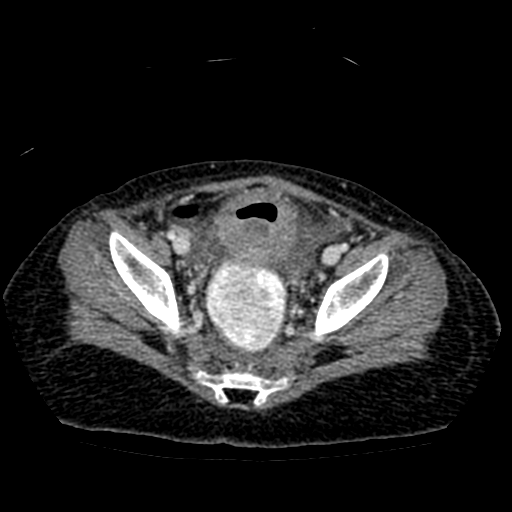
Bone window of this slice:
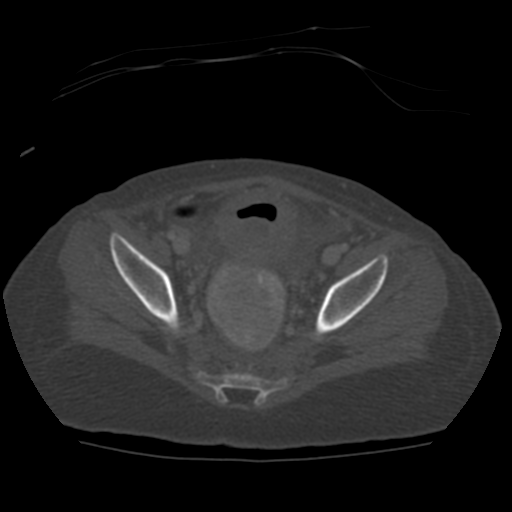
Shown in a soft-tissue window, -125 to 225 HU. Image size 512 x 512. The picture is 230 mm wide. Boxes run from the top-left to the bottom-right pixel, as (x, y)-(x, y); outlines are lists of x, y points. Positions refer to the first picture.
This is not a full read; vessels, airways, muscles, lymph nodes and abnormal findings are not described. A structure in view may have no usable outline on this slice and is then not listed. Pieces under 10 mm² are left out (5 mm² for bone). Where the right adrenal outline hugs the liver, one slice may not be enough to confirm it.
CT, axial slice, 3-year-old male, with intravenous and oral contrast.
Anatomy:
| Structure | Location |
|---|---|
| Large intestine | (168, 200)-(204, 223); 1.4 cm² |
| Rectum | outline (226, 262) (268, 268) (278, 273) (283, 281) (283, 323) (277, 337) (264, 349) (246, 351) (229, 347) (208, 313) (205, 301) (208, 279) (217, 267); 11.9 cm² |
| Urinary bladder | outline (249, 189) (275, 192) (297, 209) (298, 229) (295, 243) (291, 251) (278, 261) (262, 262) (234, 257) (222, 247) (216, 237) (214, 220) (220, 205) (228, 197); 10.3 cm² |
| Bones | outline (114, 232) (125, 238) (169, 276) (178, 313) (179, 326) (177, 331) (175, 332) (165, 322) (150, 313) (119, 274) (110, 250) (110, 237); outline (200, 372) (209, 374) (257, 374) (272, 380) (280, 376) (284, 376) (286, 379) (278, 389) (271, 391) (265, 400) (257, 404) (255, 403) (255, 400) (260, 391) (258, 389) (252, 389) (249, 387) (222, 387) (221, 391) (226, 401) (221, 401) (216, 397) (216, 392) (211, 386) (202, 383) (200, 379); outline (380, 254) (387, 257) (387, 270) (377, 293) (346, 323) (334, 330) (316, 335) (317, 313) (328, 288) |
| Skin surface | outline (222, 159) (261, 159) (296, 164) (356, 182) (425, 224) (474, 272) (494, 305) (498, 319) (497, 336) (476, 384) (446, 424) (414, 437) (263, 450) (192, 445) (139, 435) (90, 431) (72, 426) (56, 414) (26, 367) (3, 304) (4, 290) (15, 270) (62, 217) (91, 198) (155, 170) |